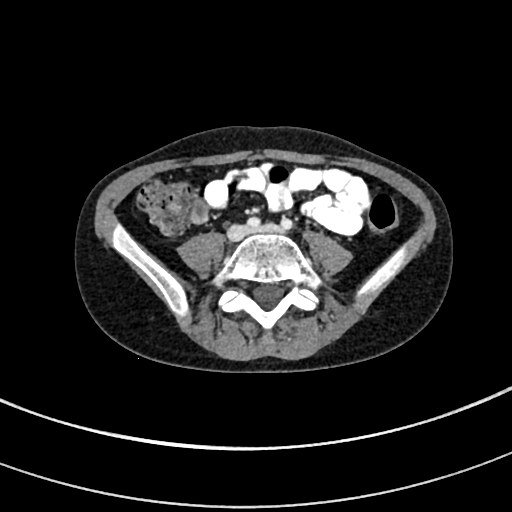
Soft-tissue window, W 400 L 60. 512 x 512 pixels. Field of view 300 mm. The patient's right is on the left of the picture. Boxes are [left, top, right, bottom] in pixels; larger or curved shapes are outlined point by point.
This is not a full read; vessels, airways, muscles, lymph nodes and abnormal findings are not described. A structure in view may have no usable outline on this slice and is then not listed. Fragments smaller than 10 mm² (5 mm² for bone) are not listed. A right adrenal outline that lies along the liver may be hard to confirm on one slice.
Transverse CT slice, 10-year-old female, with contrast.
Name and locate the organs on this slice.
- Large intestine: outline 152,178 159,179 165,184 182,181 188,183 193,188 194,198 189,218 184,228 176,234 163,235 156,225 149,222 149,215 136,207 136,196 140,185; outline 378,193 387,193 393,199 398,213 398,224 393,228 387,229 379,233 373,231 370,228 367,220 367,213 370,201 373,196; 11.9 cm²
- Small intestine: outline 264,162 280,164 290,172 298,167 316,170 337,168 361,177 369,191 362,228 354,235 337,233 300,212 303,202 323,194 335,194 323,183 310,191 294,191 290,209 271,212 262,193 238,191 234,181 228,187 226,208 211,209 205,223 190,222 194,201 204,194 207,183 222,179 229,169; 24.1 cm²
- Bones: outline 118,226 123,229 145,254 179,284 184,293 187,304 187,309 183,314 177,313 170,306 166,297 156,283 140,267 114,246 114,231; outline 261,234 279,234 288,238 309,263 319,280 318,284 311,286 305,281 296,282 289,278 270,281 225,275 219,278 226,261 236,249 246,239; outline 295,288 300,290 309,290 316,298 314,307 312,309 303,309 291,304 270,327 263,326 244,309 226,311 222,308 219,302 225,292 232,290 243,294 251,299 261,309 269,312; outline 401,250 403,251 403,257 400,264 394,272 377,287 362,292 361,290 366,283
- Skin surface: outline 224,126 298,126 325,132 404,166 420,176 439,195 449,217 453,238 451,276 439,308 410,339 376,357 339,367 291,373 224,373 177,367 143,357 117,343 92,318 80,294 74,267 78,219 92,189 113,170 145,154 191,134